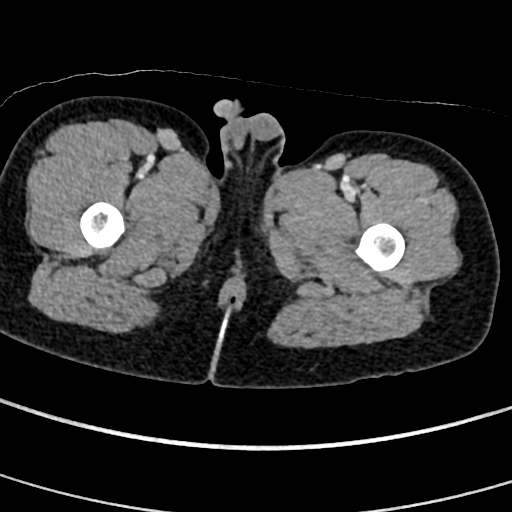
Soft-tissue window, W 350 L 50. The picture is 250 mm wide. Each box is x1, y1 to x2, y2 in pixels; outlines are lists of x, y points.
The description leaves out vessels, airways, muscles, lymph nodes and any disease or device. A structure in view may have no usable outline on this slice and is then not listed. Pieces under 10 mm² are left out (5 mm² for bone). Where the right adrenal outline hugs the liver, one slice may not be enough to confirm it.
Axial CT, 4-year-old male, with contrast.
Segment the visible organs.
The gonads are at x1=226 y1=119 x2=248 y2=143; x1=251 y1=113 x2=278 y2=140. Bone at x1=80 y1=202 x2=123 y2=247; x1=356 y1=223 x2=404 y2=270. Body surface (skin): outline [93, 95, 129, 96, 160, 102, 185, 113, 208, 131, 216, 127, 218, 110, 225, 103, 252, 113, 267, 111, 278, 119, 285, 152, 294, 159, 305, 156, 336, 134, 353, 130, 403, 133, 442, 148, 464, 166, 477, 184, 497, 242, 499, 286, 493, 317, 484, 339, 461, 359, 425, 371, 368, 379, 335, 389, 245, 392, 209, 385, 163, 385, 101, 373, 48, 357, 1, 337, 1, 162, 25, 129, 42, 113, 67, 100].